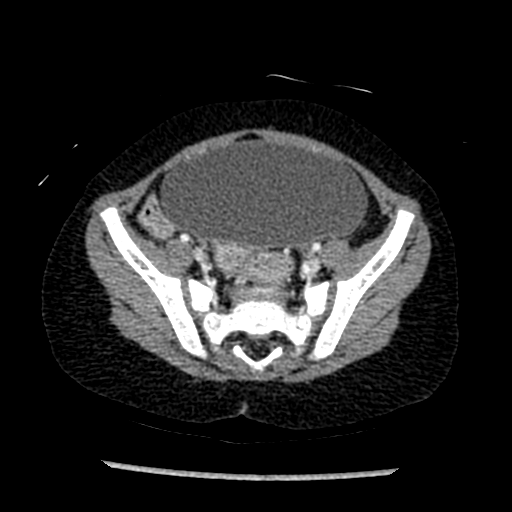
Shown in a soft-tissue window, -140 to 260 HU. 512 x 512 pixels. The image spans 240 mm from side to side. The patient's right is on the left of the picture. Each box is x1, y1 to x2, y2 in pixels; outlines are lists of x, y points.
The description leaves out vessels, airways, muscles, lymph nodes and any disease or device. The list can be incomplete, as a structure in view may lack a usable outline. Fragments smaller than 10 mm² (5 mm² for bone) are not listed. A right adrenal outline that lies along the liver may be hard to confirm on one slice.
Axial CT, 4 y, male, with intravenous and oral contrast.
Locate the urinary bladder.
Outline [241, 141, 315, 152, 349, 167, 360, 179, 366, 195, 365, 212, 359, 223, 351, 231, 333, 237, 290, 245, 264, 245, 214, 239, 173, 221, 161, 200, 163, 184, 169, 173, 192, 158]; 36.9 cm².
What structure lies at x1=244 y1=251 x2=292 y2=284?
Rectum.
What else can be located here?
Large intestine: outline [150, 194, 153, 195, 161, 211, 174, 230, 173, 234, 167, 238, 160, 239, 153, 236, 142, 226, 138, 219, 138, 212]; outline [217, 243, 259, 247, 265, 249, 250, 255, 243, 264, 240, 277, 235, 281, 231, 281, 222, 273, 215, 262, 214, 250, 215, 245]; 4.5 cm²
Bones: outline [111, 207, 116, 209, 127, 234, 152, 265, 160, 273, 179, 279, 184, 305, 192, 319, 205, 353, 204, 356, 192, 353, 183, 347, 155, 293, 124, 259, 117, 248, 100, 215]; x1=188 y1=279 x2=211 y2=311; outline [324, 282, 329, 284, 324, 309, 321, 313, 309, 317, 309, 332, 303, 343, 299, 345, 296, 345, 284, 332, 276, 329, 261, 334, 249, 333, 242, 329, 232, 330, 219, 343, 214, 343, 204, 328, 204, 318, 207, 314, 214, 312, 226, 316, 231, 314, 239, 304, 250, 301, 272, 302, 288, 316, 302, 316, 307, 313, 308, 308, 304, 296, 306, 289]; outline [236, 345, 239, 346, 241, 350, 254, 362, 259, 362, 266, 358, 278, 347, 281, 348, 281, 353, 280, 355, 264, 365, 261, 369, 257, 369, 234, 353, 233, 348]; outline [399, 210, 413, 214, 399, 251, 361, 296, 331, 353, 317, 358, 314, 355, 316, 342, 323, 325, 332, 312, 337, 283, 353, 277, 375, 255, 393, 229]
Skin surface: outline [266, 98, 299, 98, 343, 112, 387, 143, 434, 190, 453, 239, 458, 276, 458, 342, 446, 378, 433, 394, 418, 403, 360, 423, 311, 431, 281, 429, 246, 419, 183, 423, 145, 413, 85, 389, 56, 361, 44, 328, 41, 308, 42, 280, 48, 256, 84, 188, 123, 149, 176, 113, 207, 103]